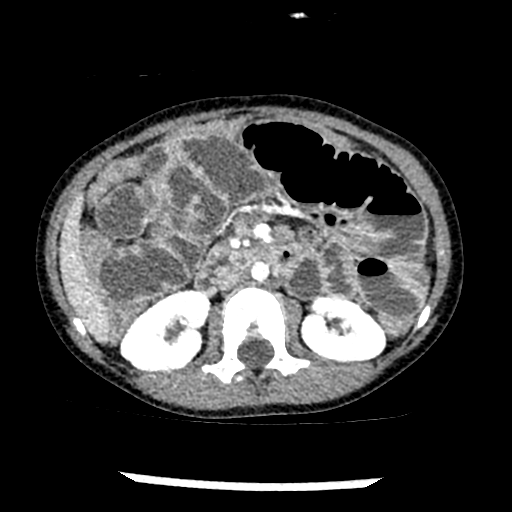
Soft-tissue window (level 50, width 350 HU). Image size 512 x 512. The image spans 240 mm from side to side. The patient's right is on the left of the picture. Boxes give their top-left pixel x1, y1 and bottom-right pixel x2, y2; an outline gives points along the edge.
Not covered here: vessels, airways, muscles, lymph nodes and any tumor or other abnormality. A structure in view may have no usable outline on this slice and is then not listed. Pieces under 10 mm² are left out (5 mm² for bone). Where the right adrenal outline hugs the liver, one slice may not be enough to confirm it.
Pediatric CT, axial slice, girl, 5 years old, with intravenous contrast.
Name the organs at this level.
Liver, large intestine, small intestine, right kidney, duodenum, spinal canal and left kidney.
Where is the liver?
Outline [81, 192, 83, 199, 78, 224, 80, 254, 87, 276, 107, 313, 108, 338, 105, 343, 96, 340, 75, 313, 64, 289, 60, 270, 59, 243, 62, 226, 72, 203].
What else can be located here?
- Large intestine: outline [83, 226, 87, 226, 95, 230, 106, 237, 109, 241, 109, 247, 100, 257, 97, 263, 95, 270, 95, 281, 92, 281, 90, 278, 84, 265, 82, 256, 80, 231]; outline [127, 156, 138, 156, 140, 158, 141, 165, 136, 175, 134, 177, 125, 177, 118, 183, 110, 187, 94, 205, 90, 209, 88, 209, 87, 191, 89, 186, 95, 181, 100, 170, 114, 158]; outline [141, 301, 146, 301, 146, 305, 127, 326, 117, 344, 111, 345, 110, 317, 106, 305, 108, 303, 125, 304]; outline [244, 113, 249, 113, 252, 115, 252, 117, 245, 122, 235, 137, 231, 137, 218, 131, 206, 131, 180, 135, 167, 139, 164, 138, 164, 136, 170, 130, 181, 125, 203, 123, 213, 119, 228, 120]; outline [275, 114, 285, 114, 310, 120, 342, 136, 353, 140, 359, 147, 340, 147, 317, 129, 302, 122, 277, 118]; outline [379, 315, 394, 320, 406, 320, 411, 318, 412, 322, 409, 329, 404, 335, 391, 339, 387, 335, 378, 320, 377, 317]
- Small intestine: outline [263, 119, 308, 126, 338, 148, 372, 156, 402, 177, 419, 200, 427, 220, 425, 264, 429, 283, 423, 305, 416, 313, 393, 317, 375, 309, 360, 295, 341, 298, 320, 294, 301, 299, 289, 293, 284, 280, 300, 255, 298, 229, 312, 224, 298, 206, 278, 193, 229, 207, 193, 276, 184, 285, 156, 297, 134, 301, 107, 301, 99, 295, 96, 289, 98, 265, 104, 255, 121, 242, 99, 227, 96, 207, 117, 186, 140, 181, 143, 152, 153, 144, 197, 134, 218, 134, 236, 139, 249, 122]
- Right kidney: outline [185, 290, 199, 292, 209, 300, 207, 316, 197, 328, 201, 336, 199, 349, 181, 367, 153, 371, 137, 369, 120, 353, 124, 334, 154, 304]
- Duodenum: outline [217, 244, 225, 244, 232, 249, 294, 244, 297, 247, 298, 255, 289, 271, 285, 274, 280, 273, 271, 264, 262, 259, 253, 261, 244, 269, 226, 267, 217, 275, 215, 292, 212, 295, 207, 295, 195, 288, 194, 281, 207, 254]
- Spinal canal: x1=236 y1=338 x2=274 y2=366
- Left kidney: outline [319, 297, 350, 302, 373, 318, 385, 335, 382, 350, 377, 355, 362, 360, 335, 359, 312, 350, 302, 336, 302, 324, 312, 312, 312, 303]
- Bones: x1=73 y1=318 x2=85 y2=334; outline [251, 287, 264, 290, 275, 297, 284, 317, 286, 351, 293, 358, 307, 360, 309, 364, 285, 375, 276, 368, 266, 367, 274, 356, 274, 348, 270, 341, 258, 332, 255, 335, 246, 335, 238, 345, 236, 356, 244, 366, 229, 382, 223, 382, 215, 374, 204, 372, 202, 367, 218, 363, 224, 355, 222, 333, 224, 305, 240, 290]; x1=417 y1=306 x2=429 y2=327
- Skin surface: outline [260, 94, 297, 95, 337, 105, 387, 128, 415, 146, 438, 172, 455, 208, 463, 250, 461, 289, 449, 321, 431, 346, 407, 368, 367, 395, 341, 407, 314, 414, 199, 420, 163, 411, 137, 399, 92, 371, 67, 348, 48, 317, 38, 287, 35, 265, 38, 225, 48, 196, 61, 175, 77, 158, 109, 136, 150, 114, 184, 102]